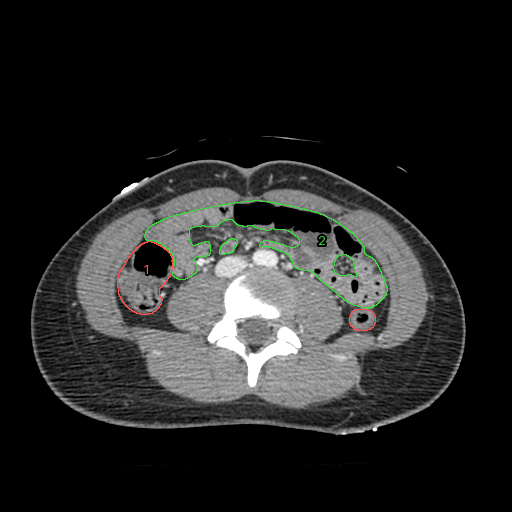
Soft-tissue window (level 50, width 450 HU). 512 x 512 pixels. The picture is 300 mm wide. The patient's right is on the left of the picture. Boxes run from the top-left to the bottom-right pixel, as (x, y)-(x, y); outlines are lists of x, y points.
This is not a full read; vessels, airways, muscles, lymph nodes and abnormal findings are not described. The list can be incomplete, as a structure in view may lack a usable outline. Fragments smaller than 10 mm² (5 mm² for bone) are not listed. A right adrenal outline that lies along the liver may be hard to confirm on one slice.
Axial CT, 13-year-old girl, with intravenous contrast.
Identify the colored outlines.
1: large intestine
2: small intestine
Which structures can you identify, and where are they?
- Large intestine: outline (147, 241) (162, 246) (170, 253) (172, 269) (170, 276) (159, 289) (159, 295) (162, 299) (159, 307) (152, 313) (140, 314) (129, 309) (121, 300) (118, 294) (117, 277) (120, 269) (135, 248); (349, 309)-(375, 330)
- Small intestine: outline (252, 200) (318, 212) (347, 228) (362, 243) (364, 252) (377, 263) (387, 287) (384, 297) (369, 308) (353, 305) (311, 271) (296, 268) (284, 252) (259, 246) (263, 240) (296, 246) (298, 238) (284, 229) (242, 226) (231, 219) (217, 226) (192, 227) (189, 230) (191, 243) (208, 241) (211, 250) (209, 255) (194, 259) (197, 270) (185, 279) (172, 275) (174, 259) (169, 250) (144, 237) (149, 226) (169, 216) with a hole (342, 254) (353, 261) (355, 276) (340, 275) (334, 271) (335, 259); (219, 238)-(237, 254)
- Skeleton: outline (254, 269) (265, 269) (272, 273) (285, 291) (288, 307) (276, 318) (253, 315) (238, 319) (235, 337) (244, 345) (245, 354) (259, 353) (275, 342) (278, 339) (277, 332) (283, 326) (295, 333) (301, 346) (294, 354) (276, 355) (266, 360) (260, 368) (255, 385) (250, 386) (245, 359) (233, 350) (221, 347) (207, 338) (226, 312) (224, 295) (229, 285) (244, 272)
- Outer skin contour: outline (208, 159) (224, 160) (243, 167) (269, 160) (295, 160) (319, 166) (372, 192) (398, 210) (427, 237) (455, 281) (465, 314) (465, 346) (461, 362) (449, 386) (432, 404) (393, 423) (360, 433) (338, 435) (259, 424) (125, 427) (87, 417) (54, 395) (36, 364) (30, 331) (32, 300) (48, 263) (59, 248) (117, 194) (127, 192) (142, 179) (177, 164)